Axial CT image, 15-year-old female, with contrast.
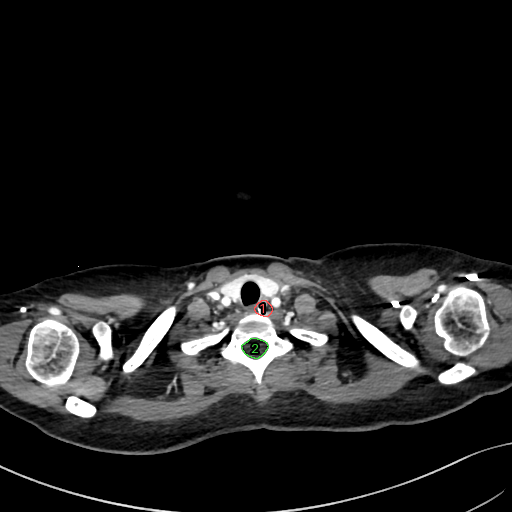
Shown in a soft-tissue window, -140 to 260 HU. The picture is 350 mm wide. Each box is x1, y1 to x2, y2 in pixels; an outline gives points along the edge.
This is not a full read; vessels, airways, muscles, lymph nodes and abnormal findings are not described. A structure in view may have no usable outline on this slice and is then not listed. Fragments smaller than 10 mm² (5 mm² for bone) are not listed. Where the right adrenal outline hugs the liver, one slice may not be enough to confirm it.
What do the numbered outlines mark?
1: esophagus
2: spinal canal
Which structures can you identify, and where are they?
[{"structure": "spinal canal", "location": ["outline [250, 338, 257, 338, 263, 340, 268, 345, 265, 352, 258, 358, 248, 356, 242, 350, 241, 345]"]},
{"structure": "esophagus", "location": ["outline [261, 300, 266, 300, 272, 307, 272, 311, 268, 316, 260, 315, 256, 313, 254, 310, 256, 304]"], "area": "1.1 cm²"},
{"structure": "bones", "location": ["outline [45, 320, 52, 320, 62, 324, 73, 333, 77, 340, 78, 352, 71, 374, 65, 382, 55, 385, 48, 385, 38, 380, 26, 366, 30, 333, 37, 324]", "outline [71, 396, 74, 396, 93, 406, 95, 409, 94, 413, 88, 417, 84, 417, 69, 411, 66, 407, 66, 402]", "outline [100, 323, 107, 325, 110, 329, 111, 355, 108, 358, 103, 358, 101, 356, 100, 345, 94, 334, 94, 327]", "outline [169, 308, 173, 308, 175, 311, 173, 320, 164, 335, 146, 358, 136, 368, 131, 371, 125, 371, 125, 363, 135, 353, 147, 330, 156, 319]", "outline [225, 330, 226, 333, 219, 341, 204, 347, 194, 354, 185, 353, 182, 349, 182, 345, 186, 342, 200, 339, 210, 335, 219, 334]", "outline [251, 314, 268, 318, 276, 335, 291, 345, 286, 352, 276, 356, 265, 367, 260, 381, 256, 380, 253, 372, 247, 366, 227, 359, 222, 354, 229, 344, 238, 322] with a hole [251, 337, 262, 338, 268, 344, 267, 351, 256, 360, 249, 358, 241, 349, 242, 344]", "outline [293, 329, 301, 329, 316, 332, 324, 335, 326, 337, 326, 340, 321, 345, 314, 345, 304, 339, 301, 339, 293, 335, 291, 332]", "outline [355, 317, 361, 318, 378, 329, 392, 342, 410, 354, 416, 360, 416, 363, 413, 366, 409, 367, 402, 365, 389, 358, 362, 334, 354, 321]", "outline [406, 306, 412, 308, 415, 311, 415, 317, 413, 322, 411, 326, 408, 328, 404, 326, 400, 318, 402, 309]", "outline [456, 288, 472, 290, 481, 297, 488, 326, 487, 334, 482, 343, 466, 355, 454, 353, 445, 347, 444, 338, 436, 332, 434, 320, 436, 313, 444, 304, 449, 293]", "outline [457, 364, 464, 364, 469, 366, 472, 368, 473, 372, 470, 375, 454, 383, 442, 382, 439, 379, 439, 376]"]},
{"structure": "skin surface", "location": ["outline [392, 242, 438, 246, 511, 265, 510, 389, 487, 395, 456, 411, 421, 423, 368, 431, 237, 431, 180, 449, 147, 455, 106, 453, 67, 443, 0, 408, 1, 294, 49, 278, 112, 264, 180, 266, 236, 254, 316, 258, 349, 246]"]}]